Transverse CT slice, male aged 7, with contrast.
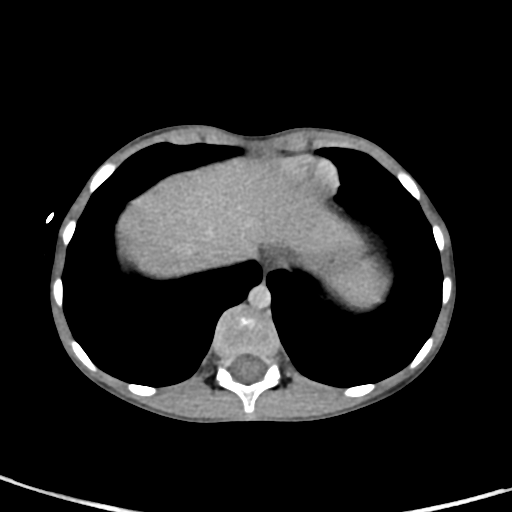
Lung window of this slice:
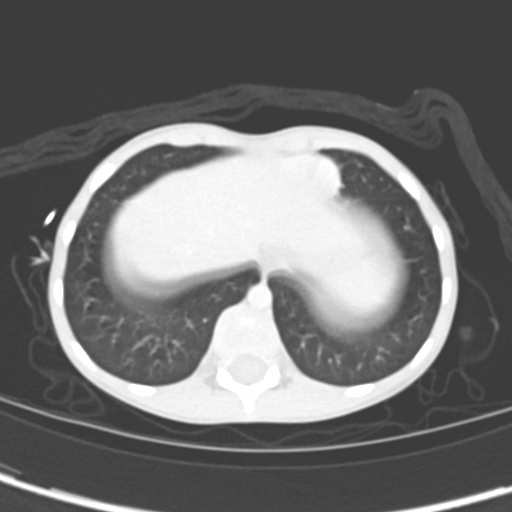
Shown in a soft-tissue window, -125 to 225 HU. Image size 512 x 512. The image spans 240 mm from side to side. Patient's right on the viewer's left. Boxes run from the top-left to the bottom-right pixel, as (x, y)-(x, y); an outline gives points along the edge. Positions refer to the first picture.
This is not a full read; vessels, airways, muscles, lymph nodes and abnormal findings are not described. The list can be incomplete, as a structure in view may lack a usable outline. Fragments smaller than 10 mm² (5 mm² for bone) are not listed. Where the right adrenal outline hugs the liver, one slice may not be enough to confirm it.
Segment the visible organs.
Right lung at outline (155, 144) (205, 144) (230, 148) (235, 152) (162, 175) (123, 202) (109, 232) (111, 260) (116, 275) (136, 290) (152, 292) (154, 286) (167, 286) (250, 263) (255, 264) (261, 273) (259, 282) (252, 285) (238, 303) (220, 313) (209, 346) (196, 369) (188, 377) (168, 385) (133, 383) (99, 367) (70, 328) (64, 312) (62, 280) (68, 245) (92, 195) (131, 156). The liver is at outline (242, 158) (257, 158) (264, 162) (293, 189) (351, 226) (364, 244) (340, 244) (311, 252) (263, 244) (248, 257) (172, 276) (148, 273) (122, 254) (117, 227) (131, 204) (168, 178). Spinal canal at (231, 353)-(264, 381). The esophagus is at (263, 249)-(285, 262). Left lung at outline (326, 148) (360, 152) (374, 160) (401, 185) (418, 204) (431, 229) (441, 269) (439, 310) (427, 338) (413, 358) (382, 379) (358, 385) (331, 385) (318, 381) (305, 375) (294, 364) (274, 322) (272, 292) (268, 286) (268, 278) (272, 274) (295, 278) (307, 289) (327, 321) (346, 328) (370, 322) (390, 305) (394, 297) (400, 278) (400, 264) (392, 243) (375, 219) (341, 197) (340, 170) (321, 153). Heart at (269, 153)-(338, 199). The stomach is at (303, 245)-(362, 275). Spleen: (327, 257)-(387, 306). Bones at (55, 280)-(61, 304); (63, 222)-(75, 243); (72, 342)-(94, 369); (91, 165)-(113, 190); (129, 384)-(154, 395); outline (273, 365) (277, 367) (279, 373) (277, 382) (271, 387) (263, 390) (257, 396) (253, 403) (253, 410) (250, 412) (247, 412) (244, 409) (244, 403) (242, 399) (234, 391) (221, 385) (217, 378) (218, 371) (220, 368) (222, 368) (230, 375) (231, 379) (234, 382) (245, 386) (250, 386) (252, 384) (262, 381) (267, 371); (345, 384)-(373, 396); (398, 174)-(419, 198); outline (430, 339) (432, 341) (432, 344) (428, 352) (415, 366) (412, 367) (411, 365) (414, 359) (425, 343); (433, 226)-(443, 249); (443, 278)-(450, 302). Skin surface at outline (178, 126) (206, 126) (244, 135) (292, 128) (332, 130) (370, 144) (408, 175) (445, 230) (452, 280) (449, 312) (441, 340) (416, 375) (367, 405) (331, 417) (306, 421) (194, 422) (144, 409) (113, 393) (81, 368) (62, 337) (54, 300) (64, 222) (108, 161) (135, 142).